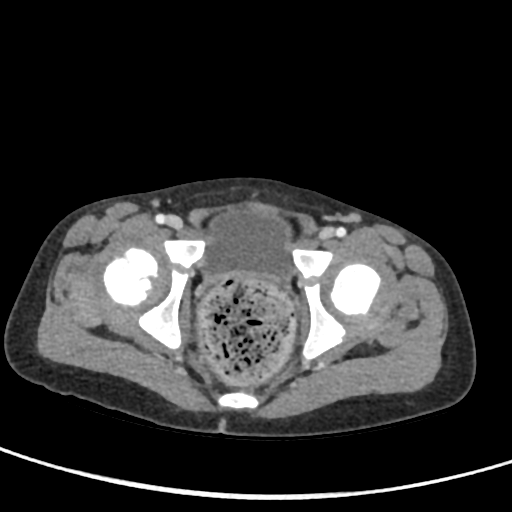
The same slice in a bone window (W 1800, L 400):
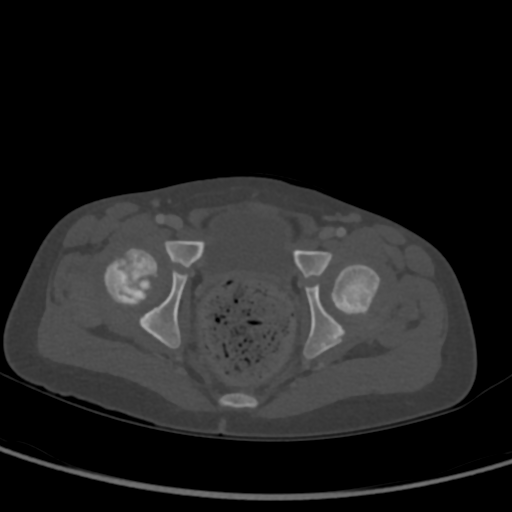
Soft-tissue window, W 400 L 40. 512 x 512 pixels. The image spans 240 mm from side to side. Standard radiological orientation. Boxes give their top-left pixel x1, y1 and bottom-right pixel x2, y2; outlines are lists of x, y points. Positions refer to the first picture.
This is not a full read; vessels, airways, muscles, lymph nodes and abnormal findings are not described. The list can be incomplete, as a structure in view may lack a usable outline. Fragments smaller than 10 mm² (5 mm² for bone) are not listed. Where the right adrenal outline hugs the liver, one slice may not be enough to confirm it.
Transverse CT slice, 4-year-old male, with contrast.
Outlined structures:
[{"structure": "head of the right femur", "location": ["x1=104 y1=248 x2=158 y2=304"], "area": "area 4.9 cm²"},
{"structure": "rectum", "location": ["outline [236, 275, 257, 276, 271, 282, 288, 296, 295, 309, 296, 331, 292, 352, 275, 375, 257, 385, 235, 386, 221, 380, 206, 363, 198, 343, 196, 318, 201, 299, 219, 281]"], "area": "area 19.8 cm²"},
{"structure": "bladder", "location": ["outline [238, 210, 271, 214, 288, 224, 288, 247, 292, 264, 292, 274, 288, 280, 256, 273, 232, 273, 214, 279, 207, 279, 203, 275, 201, 261, 211, 221, 224, 212]"], "area": "area 11.7 cm²"},
{"structure": "head of the left femur", "location": ["x1=331 y1=264 x2=379 y2=314"], "area": "area 4.2 cm²"},
{"structure": "remaining bones", "location": ["outline [173, 270, 181, 274, 187, 274, 187, 279, 183, 287, 177, 310, 180, 343, 175, 348, 171, 348, 164, 344, 139, 324, 141, 316, 158, 306, 168, 296, 172, 284]", "x1=164 y1=240 x2=204 y2=267", "x1=219 y1=393 x2=257 y2=407", "x1=293 y1=249 x2=332 y2=278", "outline [316, 284, 319, 285, 319, 300, 321, 305, 341, 325, 345, 332, 339, 343, 308, 359, 304, 355, 304, 347, 310, 332, 311, 314, 305, 287, 311, 287]"]},
{"structure": "body surface (skin)", "location": ["outline [230, 177, 268, 178, 319, 192, 385, 218, 430, 244, 444, 258, 457, 280, 473, 331, 475, 373, 464, 396, 449, 408, 425, 419, 374, 431, 316, 439, 232, 439, 162, 429, 47, 390, 26, 380, 10, 366, 1, 351, 2, 328, 38, 250, 64, 217, 82, 206, 106, 198]"]}]